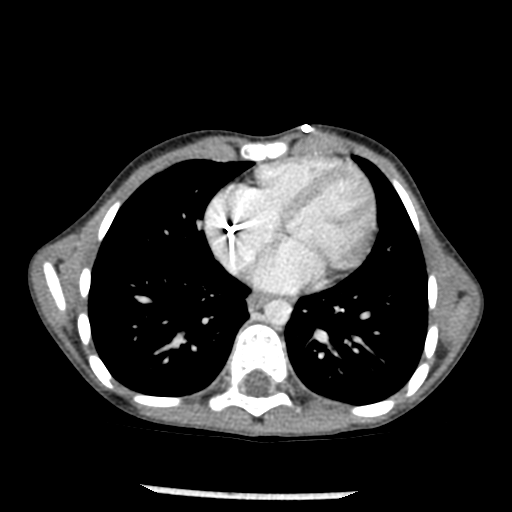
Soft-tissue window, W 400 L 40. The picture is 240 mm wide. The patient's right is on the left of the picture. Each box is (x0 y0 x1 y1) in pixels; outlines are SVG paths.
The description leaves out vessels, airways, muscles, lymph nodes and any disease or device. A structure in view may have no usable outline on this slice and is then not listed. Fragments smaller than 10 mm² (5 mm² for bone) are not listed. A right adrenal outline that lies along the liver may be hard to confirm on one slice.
Axial CT, girl, 7 years old, with intravenous and oral contrast.
Structures:
Right lung: outline M186 160L251 163L212 196L203 216L195 222L214 259L249 290L244 298L248 316L237 330L223 366L206 386L183 395H151L131 389L117 380L96 349L88 314L92 269L102 241L122 205L147 180Z with a hole M182 330L187 341L177 349H165Z; area 58.5 cm²
Heart: outline M304 155L347 158L365 176L375 203L373 238L358 265L320 289L301 294L265 291L237 277L218 259L206 235V211L216 195L229 184L254 183V171L259 164Z; area 40.8 cm²
Vertebral canal: outline M254 369H261L266 372L270 380L269 388L260 396L253 395L244 384L246 374Z
Esophagus: (249 295 264 308)
Left lung: outline M358 158L372 163L399 197L419 241L427 276V326L417 365L398 390L383 399L364 404L333 399L306 386L290 361L285 338L286 325L298 300L331 288L347 277L362 264L374 244L379 230L376 195L357 162Z with a hole M318 327L327 332L336 355L313 337Z; area 41.1 cm²
Bone: outline M46 263L51 265L58 279L65 303V307L62 310L58 307L47 283L46 275L44 272V265Z; (78 314 90 343); (79 268 90 296); (89 356 112 387); (98 203 119 239); (135 395 178 407); outline M257 324L272 330L282 344L285 376L281 381H276L261 368H254L238 382L237 390L241 394L255 398L283 393L289 399L290 405L279 404L257 416L243 407L232 404L219 410L213 409L210 401L224 394L232 386L231 362L239 335L248 327Z; outline M277 142L283 143L285 145V150L276 157L266 156L263 159L256 160L249 157H245L242 154V148L245 145H266Z; (353 400 393 416); outline M394 180L404 189L414 207L419 224L418 230L414 226L406 207L394 185Z; (407 364 428 395); (425 326 437 357); (428 276 437 308)
Body surface (skin): outline M310 124L351 130L388 150L405 168L436 224L475 277L482 295V313L458 361L427 396L397 418L376 427L313 440L246 438L163 425L135 417L111 403L79 373L42 322L28 283V271L34 255L81 216L135 158L166 140L202 130L262 135Z